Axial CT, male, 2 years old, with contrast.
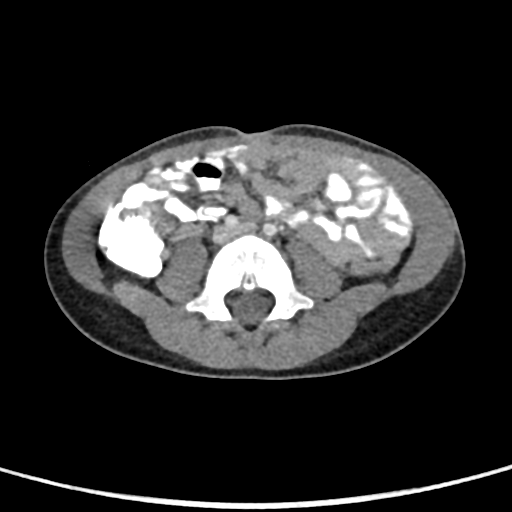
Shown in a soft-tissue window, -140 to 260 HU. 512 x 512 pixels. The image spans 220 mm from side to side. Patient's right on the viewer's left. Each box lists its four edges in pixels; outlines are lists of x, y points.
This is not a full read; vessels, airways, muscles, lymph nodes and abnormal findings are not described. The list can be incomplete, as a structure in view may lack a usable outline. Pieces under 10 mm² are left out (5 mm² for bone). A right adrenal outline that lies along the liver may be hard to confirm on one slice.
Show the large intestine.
Outline (116, 202) (125, 208) (142, 208) (151, 214) (152, 224) (163, 242) (162, 265) (156, 277) (144, 277) (114, 263) (100, 247) (98, 236) (101, 224) (111, 205); left=147, top=166, right=161, bottom=174; outline (394, 254) (397, 254) (399, 257) (394, 267) (388, 271) (375, 272) (365, 276) (352, 276) (348, 274) (350, 266) (355, 262) (379, 260); 8.0 cm².
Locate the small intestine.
Outline (252, 141) (279, 142) (336, 152) (371, 164) (392, 184) (410, 211) (412, 232) (406, 247) (380, 257) (351, 261) (347, 270) (341, 270) (287, 223) (280, 220) (268, 223) (240, 221) (235, 200) (224, 201) (218, 190) (194, 189) (181, 198) (187, 206) (196, 210) (203, 204) (209, 204) (227, 208) (228, 212) (218, 223) (199, 220) (197, 223) (202, 226) (203, 234) (177, 241) (170, 256) (164, 259) (165, 245) (154, 225) (153, 214) (138, 205) (126, 206) (122, 201) (125, 190) (143, 176) (156, 176) (175, 162) with a hole (225, 156) (263, 196) (264, 210) (245, 192) (241, 182) (219, 181) (224, 175) (222, 159) with a hole (269, 159) (280, 162) (277, 174) (283, 179) (281, 182) (262, 175) (261, 171) (267, 167) (265, 162); 38.3 cm².
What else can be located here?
Bones: outline (245, 235) (258, 237) (276, 249) (290, 272) (295, 290) (312, 301) (310, 307) (299, 308) (287, 319) (268, 320) (276, 304) (275, 296) (264, 287) (235, 287) (223, 296) (224, 305) (231, 317) (229, 320) (210, 320) (201, 311) (186, 308) (188, 303) (202, 294) (208, 272) (220, 250)
Skin surface: outline (289, 124) (332, 128) (382, 146) (416, 166) (444, 195) (459, 227) (464, 249) (464, 273) (454, 300) (430, 328) (399, 351) (365, 367) (320, 377) (272, 380) (211, 378) (155, 367) (105, 349) (74, 326) (50, 290) (44, 252) (56, 213) (81, 185) (121, 158) (178, 132) (206, 126) (262, 130)